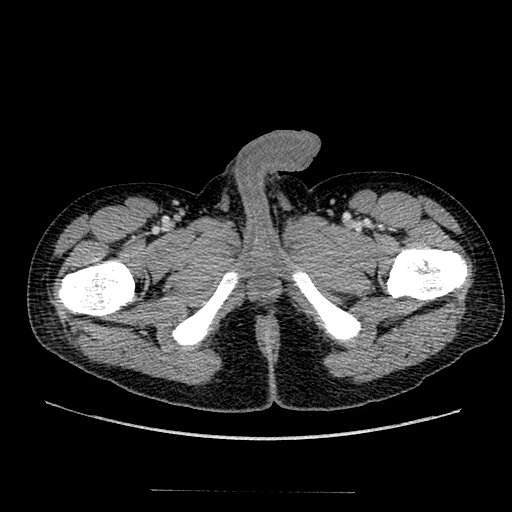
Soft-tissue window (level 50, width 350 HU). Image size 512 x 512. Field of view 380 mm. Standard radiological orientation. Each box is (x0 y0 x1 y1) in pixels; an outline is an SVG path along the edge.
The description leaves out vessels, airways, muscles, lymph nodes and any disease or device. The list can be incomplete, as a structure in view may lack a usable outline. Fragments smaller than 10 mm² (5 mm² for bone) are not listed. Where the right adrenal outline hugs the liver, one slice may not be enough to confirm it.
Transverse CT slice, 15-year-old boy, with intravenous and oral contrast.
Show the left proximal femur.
Outline M405 250L456 252L465 263L462 282L456 289L428 299L407 294L399 298L393 297L387 288L388 277L397 254Z.
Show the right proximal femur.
Outline M112 262L124 264L134 281L133 296L126 303L108 314L98 315L76 311L63 302L58 291L66 275L97 264Z.
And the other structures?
Other bones: outline M231 272L236 275L233 287L214 314L204 336L194 344L184 345L179 343L172 334L174 330L184 320L192 316L205 305V303L214 294L223 277Z; outline M299 272L306 274L316 289L328 301L350 314L359 323L360 328L355 335L347 339H340L328 331L317 310L302 292L294 278V275Z
Outer skin contour: outline M276 130H300L317 138V153L301 172V178L308 184L352 172H398L422 178L456 199L483 231L497 263L504 305L501 324L495 335L412 391L388 401L340 412L290 411L271 407L241 415L178 407L136 395L81 371L39 342L28 316L30 264L42 235L69 204L93 190L134 182L198 190L220 173L245 145Z